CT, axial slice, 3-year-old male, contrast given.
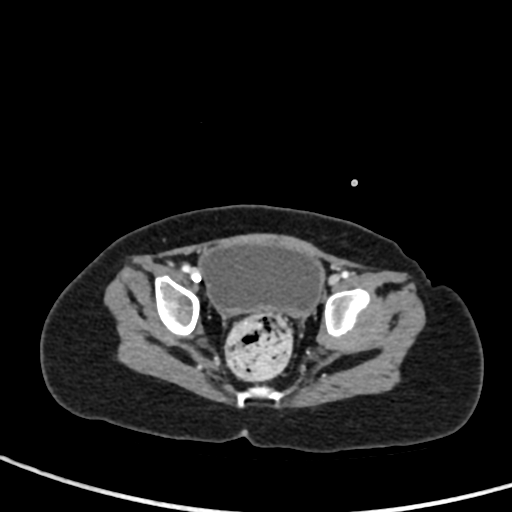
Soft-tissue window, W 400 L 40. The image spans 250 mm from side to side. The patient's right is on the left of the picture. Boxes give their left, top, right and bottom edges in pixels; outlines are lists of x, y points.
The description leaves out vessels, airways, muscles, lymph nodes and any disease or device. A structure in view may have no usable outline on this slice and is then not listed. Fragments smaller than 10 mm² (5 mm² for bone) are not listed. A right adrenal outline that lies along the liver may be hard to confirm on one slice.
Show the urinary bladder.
Outline (241, 240) (284, 242) (316, 257) (323, 267) (324, 281) (315, 308) (306, 314) (253, 311) (230, 316) (222, 313) (210, 299) (199, 261) (208, 250).
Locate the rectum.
Outline (261, 313) (278, 316) (285, 322) (292, 337) (291, 353) (286, 366) (274, 377) (248, 381) (231, 370) (225, 357) (225, 343) (238, 321).
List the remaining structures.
- Bones: left=155, top=276, right=199, bottom=335; left=238, top=388, right=281, bottom=405; left=325, top=289, right=369, bottom=336
- Skin surface: outline (235, 204) (307, 210) (359, 224) (391, 240) (429, 277) (456, 293) (473, 318) (483, 353) (481, 391) (469, 418) (449, 435) (425, 443) (336, 453) (306, 453) (259, 447) (242, 441) (203, 443) (165, 439) (85, 419) (60, 405) (44, 381) (40, 339) (48, 313) (66, 286) (104, 249) (133, 230) (175, 214)